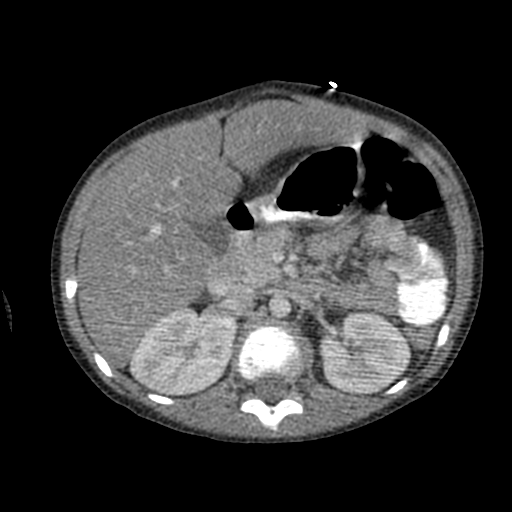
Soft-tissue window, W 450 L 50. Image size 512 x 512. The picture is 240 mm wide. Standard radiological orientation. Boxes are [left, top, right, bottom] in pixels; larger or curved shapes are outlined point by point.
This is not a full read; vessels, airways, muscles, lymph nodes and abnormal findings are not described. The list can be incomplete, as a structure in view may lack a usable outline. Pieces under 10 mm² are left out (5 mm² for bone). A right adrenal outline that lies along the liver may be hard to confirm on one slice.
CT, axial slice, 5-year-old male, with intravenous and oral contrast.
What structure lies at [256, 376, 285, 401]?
Spinal canal.
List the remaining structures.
Liver: outline 270,99 306,102 349,114 367,123 369,133 360,142 338,140 311,147 301,153 267,191 250,199 229,201 218,219 196,221 191,229 209,252 201,296 191,305 168,311 156,319 143,333 127,365 123,369 117,368 98,349 86,330 78,297 80,243 100,187 129,154 162,132 185,122
Right kidney: outline 183,309 231,317 235,323 231,353 221,375 203,389 185,395 159,393 137,381 130,364 148,330 163,317
Gallbladder: [193, 221, 229, 253]
Duodenum: outline 235,201 244,202 251,211 255,222 255,231 248,239 240,244 233,253 232,269 237,285 230,295 220,297 209,290 206,283 206,274 211,264 221,257 230,247 230,232 225,223 224,211; [288, 282, 335, 297]
Pancreas: outline 283,224 289,226 293,232 293,241 290,247 254,277 247,281 242,281 234,268 234,255 251,239 266,230
Stomach: outline 342,143 354,144 360,160 355,201 346,216 330,224 285,221 264,226 258,221 252,203 270,192 301,156 316,148
Small intestine: outline 354,221 397,224 410,236 430,238 444,247 449,261 448,295 438,318 412,323 380,311 351,310 340,304 338,281 328,261 311,256 305,242 312,232
Left kidney: outline 355,312 374,313 388,319 400,331 409,348 409,361 404,372 386,387 371,393 349,392 333,386 321,362 322,344 332,320
Large intestine: outline 372,135 398,141 430,169 450,216 453,231 451,246 436,237 412,235 396,219 376,213 366,193 362,154 365,141; [404, 324, 434, 353]
Skeleton: [65, 280, 77, 298]; [95, 354, 111, 376]; [149, 394, 172, 404]; [238, 327, 297, 377]; outline 249,399 258,399 270,408 273,408 282,400 290,399 297,402 302,407 302,411 300,413 289,413 285,415 277,423 274,429 269,425 265,425 255,414 251,412 245,412 242,410 242,404; [387, 380, 406, 393]; [438, 325, 449, 345]
Outer skin contour: outline 270,80 302,82 348,92 392,108 430,131 459,167 477,207 483,241 481,290 473,320 455,359 442,378 417,399 371,423 319,439 282,443 221,441 177,431 146,419 111,399 88,377 68,349 56,319 50,277 52,243 58,219 72,189 94,158 118,136 158,114 241,86